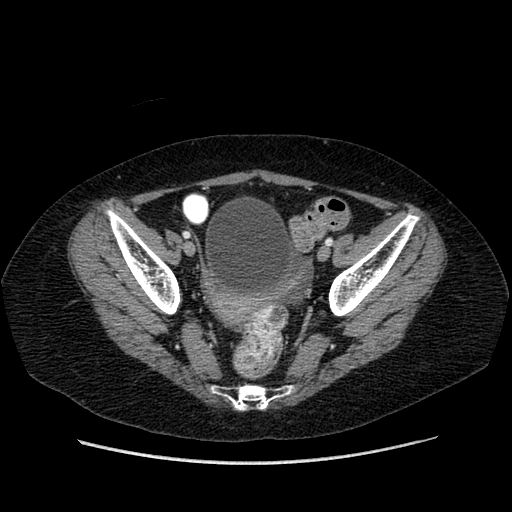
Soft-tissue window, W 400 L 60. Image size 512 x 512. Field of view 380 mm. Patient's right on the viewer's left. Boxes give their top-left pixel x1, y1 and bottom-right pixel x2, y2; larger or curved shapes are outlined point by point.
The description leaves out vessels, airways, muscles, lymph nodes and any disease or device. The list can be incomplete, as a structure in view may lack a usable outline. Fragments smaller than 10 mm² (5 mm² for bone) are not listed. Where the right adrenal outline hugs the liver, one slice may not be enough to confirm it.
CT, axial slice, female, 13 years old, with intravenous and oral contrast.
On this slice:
| Organ or tissue | Where |
|---|---|
| Large intestine | x1=181 y1=192 x2=209 y2=223; outline [270, 304, 281, 304, 287, 310, 288, 322, 281, 331, 281, 352, 271, 373, 260, 379, 250, 380, 239, 374, 234, 368, 232, 353, 251, 315]; x1=288 y1=196 x2=352 y2=252; about 33.0 cm² on this slice |
| Urinary bladder | outline [242, 198, 256, 199, 271, 206, 279, 214, 290, 240, 290, 255, 282, 274, 272, 286, 258, 292, 239, 292, 227, 288, 215, 276, 206, 259, 206, 231, 210, 219, 225, 204]; about 35.6 cm² on this slice |
| Skeleton | outline [108, 211, 113, 212, 123, 220, 171, 270, 178, 284, 180, 295, 179, 303, 173, 313, 169, 314, 161, 310, 138, 283, 124, 259, 113, 232]; x1=210 y1=385 x2=292 y2=409; outline [408, 215, 416, 216, 417, 220, 387, 273, 353, 309, 343, 315, 336, 315, 331, 310, 329, 303, 329, 292, 335, 278, 367, 255] |
| Outer skin contour | outline [225, 134, 303, 134, 358, 144, 399, 162, 448, 198, 484, 238, 509, 288, 499, 332, 484, 366, 450, 387, 356, 429, 310, 439, 260, 439, 244, 443, 196, 441, 149, 433, 104, 419, 37, 381, 20, 354, 1, 292, 1, 276, 28, 231, 69, 190, 121, 162, 175, 142] |